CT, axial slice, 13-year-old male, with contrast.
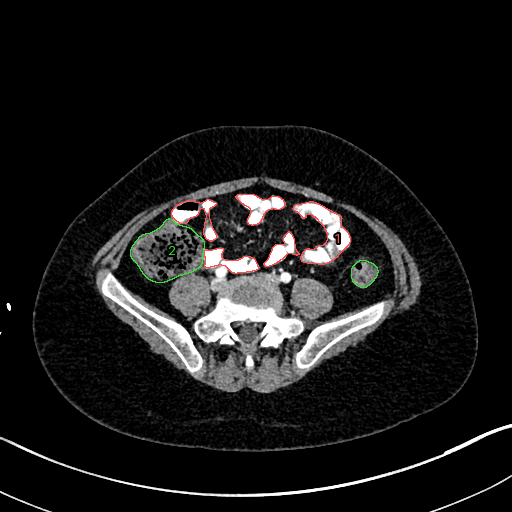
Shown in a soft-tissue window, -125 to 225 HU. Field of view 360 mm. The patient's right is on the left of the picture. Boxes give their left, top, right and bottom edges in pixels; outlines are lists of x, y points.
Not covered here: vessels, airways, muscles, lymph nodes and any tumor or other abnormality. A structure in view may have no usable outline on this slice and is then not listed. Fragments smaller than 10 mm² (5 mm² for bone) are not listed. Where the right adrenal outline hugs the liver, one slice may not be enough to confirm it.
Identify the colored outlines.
1: small intestine
2: large intestine
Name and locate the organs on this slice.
Large intestine: outline (168, 218) (191, 228) (203, 239) (202, 263) (191, 272) (164, 282) (155, 282) (142, 273) (131, 258) (130, 249) (139, 236) (155, 230); left=351, top=260, right=378, bottom=287
Small intestine: outline (206, 199) (216, 202) (216, 204) (209, 209) (209, 218) (216, 234) (216, 238) (211, 241) (206, 239) (203, 234) (204, 222) (206, 217) (203, 208) (199, 210) (196, 216) (191, 217) (186, 223) (179, 223) (171, 215) (172, 209) (181, 202) (186, 200) (193, 200) (200, 203); outline (216, 248) (223, 248) (221, 256) (226, 260) (237, 260) (243, 256) (250, 256) (255, 259) (258, 269) (234, 273) (231, 272) (224, 265) (220, 264) (205, 267) (204, 250) (211, 250); outline (237, 194) (254, 194) (262, 199) (267, 199) (271, 196) (278, 196) (283, 199) (285, 205) (280, 209) (269, 209) (265, 212) (259, 223) (251, 225) (247, 222) (250, 209) (235, 197); outline (288, 231) (292, 234) (294, 238) (295, 248) (299, 254) (296, 255) (288, 253) (276, 263) (269, 266) (265, 266) (263, 263) (268, 258) (272, 247) (275, 244) (283, 244) (283, 237); outline (309, 201) (316, 202) (339, 214) (342, 218) (341, 225) (348, 232) (350, 237) (349, 244) (338, 256) (324, 264) (307, 263) (300, 259) (300, 256) (305, 249) (313, 249) (318, 245) (322, 245) (327, 239) (324, 227) (314, 216) (307, 214) (306, 217) (303, 218) (292, 208) (295, 204)
Bones: outline (109, 274) (137, 302) (154, 313) (179, 324) (188, 333) (202, 361) (198, 369) (191, 371) (177, 352) (154, 329) (104, 294) (102, 285); outline (222, 298) (226, 298) (233, 304) (248, 308) (258, 310) (271, 308) (279, 318) (298, 320) (303, 327) (298, 334) (285, 337) (276, 347) (272, 345) (264, 346) (262, 341) (266, 336) (261, 333) (266, 322) (254, 321) (248, 317) (234, 320) (229, 324) (237, 336) (235, 340) (231, 336) (229, 337) (232, 343) (221, 343) (220, 338) (215, 341) (205, 341) (196, 332) (195, 324) (201, 318) (211, 313); left=246, top=356, right=252, bottom=366; outline (382, 303) (382, 312) (374, 322) (345, 335) (333, 343) (309, 366) (298, 366) (296, 356) (306, 344) (310, 334) (317, 327) (352, 316)
Skin surface: outline (289, 125) (328, 132) (378, 160) (410, 189) (448, 237) (467, 276) (477, 322) (475, 361) (461, 388) (434, 411) (379, 435) (332, 447) (279, 453) (161, 445) (113, 431) (85, 416) (61, 395) (48, 377) (36, 350) (32, 327) (42, 276) (69, 225) (132, 168) (176, 138) (217, 126)